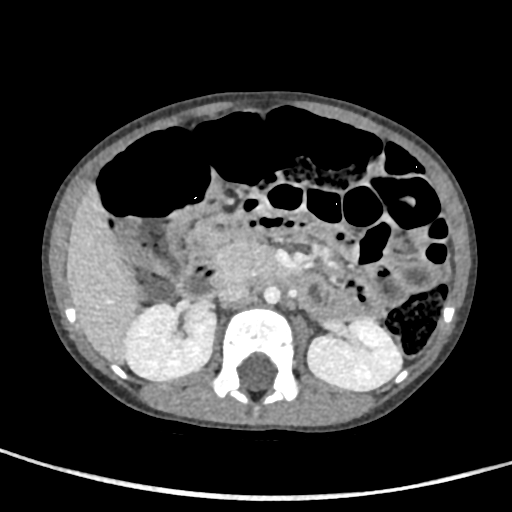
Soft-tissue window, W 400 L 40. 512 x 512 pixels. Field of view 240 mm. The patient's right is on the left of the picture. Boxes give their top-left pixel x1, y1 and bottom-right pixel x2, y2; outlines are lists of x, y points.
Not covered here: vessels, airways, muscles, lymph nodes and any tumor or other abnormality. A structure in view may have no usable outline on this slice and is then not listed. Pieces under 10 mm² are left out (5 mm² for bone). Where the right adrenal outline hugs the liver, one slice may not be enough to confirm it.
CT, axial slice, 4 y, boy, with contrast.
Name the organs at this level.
Liver, large bowel, right kidney, duodenum, small bowel, pancreas, vertebral canal and left kidney.
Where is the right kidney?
Outline [159, 304, 169, 305, 176, 310, 177, 331, 184, 322, 184, 315, 191, 310, 208, 310, 213, 313, 216, 322, 212, 350, 201, 367, 179, 377, 153, 380, 138, 375, 129, 367, 124, 346, 126, 334, 134, 320, 147, 308]; area 12.0 cm².
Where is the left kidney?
Outline [360, 319, 373, 322, 390, 337, 402, 362, 400, 369, 387, 381, 363, 391, 329, 383, 315, 375, 307, 363, 307, 351, 314, 338, 328, 336, 349, 341, 352, 336, 348, 325]; area 10.5 cm².
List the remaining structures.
Liver: outline [90, 185, 97, 195, 104, 225, 123, 256, 136, 287, 135, 310, 123, 339, 121, 364, 108, 361, 89, 342, 69, 290, 67, 256, 70, 233]; area 17.0 cm²
Large bowel: outline [283, 103, 315, 110, 391, 138, 414, 153, 428, 172, 426, 175, 404, 176, 377, 172, 342, 192, 286, 181, 279, 181, 263, 191, 221, 183, 221, 207, 199, 217, 183, 234, 184, 264, 177, 281, 176, 297, 167, 302, 142, 300, 134, 274, 106, 226, 94, 183, 98, 168, 128, 142, 154, 128, 172, 123, 194, 124, 233, 110, 261, 109]; outline [439, 282, 444, 282, 448, 286, 449, 294, 437, 329, 426, 349, 420, 355, 409, 359, 403, 354, 396, 339, 384, 326, 384, 317, 392, 306, 401, 303, 411, 292, 427, 289]; area 68.5 cm²
Duodenum: x1=179 y1=260 x2=222 y2=299; x1=250 y1=269 x2=305 y2=289; area 5.0 cm²
Small bowel: outline [374, 175, 394, 178, 422, 176, 431, 182, 449, 228, 446, 242, 450, 266, 447, 279, 410, 290, 401, 300, 388, 306, 377, 319, 317, 321, 307, 315, 298, 293, 309, 274, 322, 265, 335, 270, 355, 270, 351, 262, 311, 235, 288, 234, 235, 241, 220, 246, 207, 257, 191, 261, 187, 258, 187, 231, 202, 218, 234, 211, 250, 193, 264, 193, 280, 183, 344, 193]; area 47.8 cm²
Pancreas: x1=213 y1=242 x2=280 y2=283; area 4.2 cm²
Vertebral canal: x1=240 y1=354 x2=274 y2=387
Bone: x1=66 y1=308 x2=75 y2=321; x1=112 y1=365 x2=126 y2=377; outline [254, 309, 270, 310, 280, 315, 289, 327, 293, 352, 291, 374, 297, 390, 290, 400, 283, 397, 265, 403, 266, 398, 276, 391, 273, 386, 278, 369, 266, 353, 258, 350, 251, 352, 236, 366, 239, 380, 236, 390, 246, 398, 245, 402, 234, 397, 229, 391, 221, 397, 214, 389, 214, 381, 223, 368, 224, 339, 230, 323, 239, 314]; x1=396 y1=371 x2=406 y2=381; x1=444 y1=308 x2=453 y2=321
Body surface (skin): outline [257, 91, 332, 98, 360, 106, 399, 124, 425, 142, 445, 163, 457, 181, 471, 214, 477, 251, 476, 280, 467, 319, 455, 345, 439, 367, 409, 397, 385, 415, 364, 425, 321, 433, 230, 431, 152, 417, 116, 399, 82, 369, 61, 341, 48, 310, 41, 267, 44, 227, 58, 189, 79, 161, 112, 133, 165, 106, 209, 94]